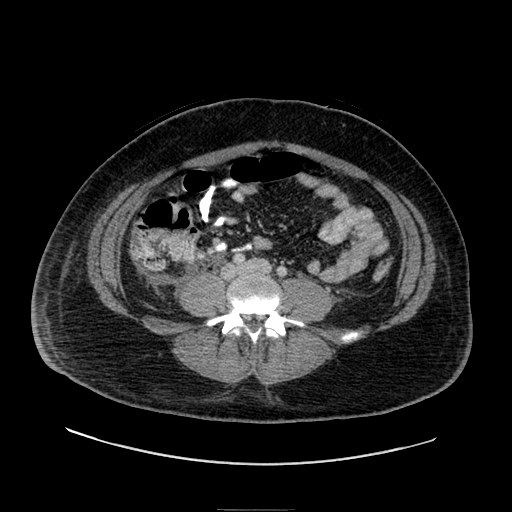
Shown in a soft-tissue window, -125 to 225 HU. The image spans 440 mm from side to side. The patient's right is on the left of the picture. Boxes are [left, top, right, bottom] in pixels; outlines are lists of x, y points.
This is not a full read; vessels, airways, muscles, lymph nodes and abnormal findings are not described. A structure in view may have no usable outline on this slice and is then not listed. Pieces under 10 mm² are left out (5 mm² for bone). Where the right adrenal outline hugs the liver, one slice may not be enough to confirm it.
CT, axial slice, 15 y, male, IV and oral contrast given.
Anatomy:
[{"structure": "small intestine", "location": ["outline 193,168 207,169 219,182 229,178 240,185 251,184 257,186 258,189 254,195 240,202 231,199 221,187 215,190 209,208 209,215 211,217 219,215 236,216 239,219 235,225 226,228 212,229 200,221 197,206 203,193 200,191 183,193 178,182 180,176 186,170", "outline 214,238 223,240 226,244 226,248 224,250 219,251 212,250 210,248 210,243", "outline 257,234 264,236 270,240 272,245 269,249 237,251 230,250 231,248 248,244", "outline 300,172 328,180 345,194 353,205 364,205 373,210 374,219 382,227 389,242 388,248 381,256 377,259 370,257 362,270 339,283 332,284 317,278 308,270 308,265 318,260 323,272 335,264 339,256 350,247 349,240 332,244 317,237 323,223 341,210 332,204 332,197 320,197 313,193 312,187 301,183 296,177"], "area": "53.5 cm²"},
{"structure": "large intestine", "location": ["outline 159,195 176,195 189,203 198,227 196,247 203,253 199,260 190,263 177,262 168,257 164,268 148,271 130,259 128,240 139,210 149,200", "outline 279,151 290,151 302,156 304,159 303,168 299,172 283,179 256,183 243,183 237,181 225,172 229,164 243,156", "outline 388,256 393,257 393,261 388,272 380,280 375,281 372,276 376,266 380,261"], "area": "48.6 cm²"},
{"structure": "bones", "location": ["outline 252,296 268,299 276,296 278,298 278,304 274,310 278,315 287,320 301,322 302,325 291,321 284,321 283,325 285,333 283,335 278,334 276,337 268,335 266,332 267,328 265,326 265,322 270,315 268,313 240,313 239,316 243,322 243,325 235,326 225,333 222,331 224,325 223,320 211,325 208,324 208,322 214,318 229,314 234,307 232,304 232,300 234,298 244,300", "[233, 329, 239, 334]", "[250, 330, 259, 341]", "[344, 333, 356, 339]"]},
{"structure": "skin surface", "location": ["outline 239,96 296,98 359,114 390,132 435,181 465,243 473,322 469,356 460,374 448,387 418,403 382,415 292,423 241,423 184,417 119,403 72,381 44,362 36,348 30,322 32,289 44,248 77,190 118,148 149,126 186,108"]}]